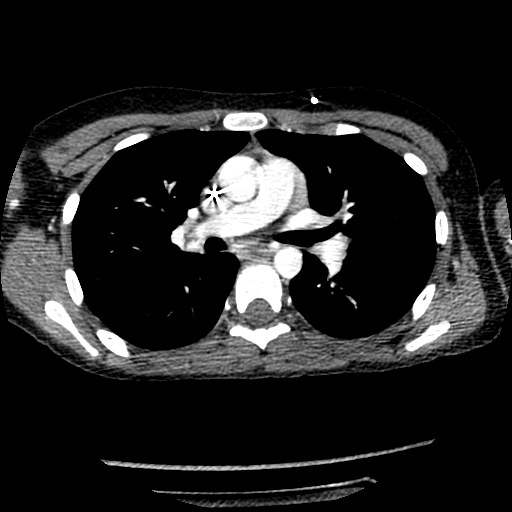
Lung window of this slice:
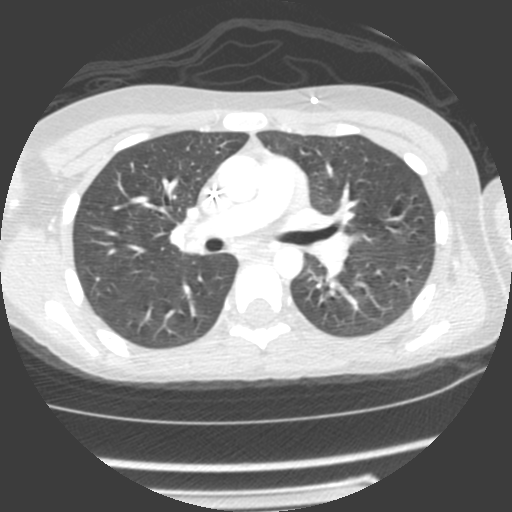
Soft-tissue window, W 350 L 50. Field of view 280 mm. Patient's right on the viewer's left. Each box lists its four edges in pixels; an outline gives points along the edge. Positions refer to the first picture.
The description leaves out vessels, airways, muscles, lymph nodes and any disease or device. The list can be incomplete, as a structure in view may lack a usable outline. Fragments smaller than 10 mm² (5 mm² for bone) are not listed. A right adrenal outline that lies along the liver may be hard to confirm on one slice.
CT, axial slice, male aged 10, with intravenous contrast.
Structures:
| Organ or tissue | Where |
|---|---|
| Spinal canal | outline (255, 300) (265, 301) (270, 306) (271, 309) (271, 320) (268, 323) (261, 326) (249, 324) (244, 317) (244, 313) (248, 305) |
| Right lung | outline (182, 130) (244, 132) (248, 135) (245, 144) (217, 167) (200, 190) (197, 202) (185, 211) (183, 220) (169, 234) (170, 242) (181, 252) (189, 254) (206, 254) (206, 242) (218, 238) (223, 243) (220, 251) (233, 255) (238, 266) (223, 307) (205, 334) (183, 345) (154, 349) (125, 339) (94, 312) (74, 265) (72, 230) (83, 193) (116, 153) (151, 138) with a hole (164, 179) (176, 181) (171, 198) (163, 186) with a hole (139, 196) (144, 196) (153, 206) (131, 200) |
| Left lung | outline (264, 130) (303, 136) (359, 134) (399, 156) (421, 178) (434, 215) (433, 264) (410, 306) (393, 322) (367, 335) (339, 337) (318, 329) (297, 308) (290, 293) (290, 283) (301, 271) (306, 253) (325, 267) (325, 279) (331, 295) (338, 289) (344, 290) (335, 278) (342, 270) (354, 237) (337, 231) (308, 245) (303, 243) (307, 231) (326, 228) (337, 222) (345, 224) (354, 215) (350, 209) (355, 202) (348, 199) (348, 190) (345, 189) (340, 206) (333, 213) (322, 213) (314, 208) (310, 203) (306, 174) (291, 159) (273, 153) (261, 143) (258, 135) |
| Esophagus | left=244, top=247, right=265, bottom=260 |
| Bones | outline (50, 300) (59, 303) (63, 307) (81, 336) (97, 351) (96, 355) (92, 355) (67, 328) (48, 316) (44, 307) (46, 302); left=63, top=194, right=79, bottom=222; outline (69, 269) (75, 274) (81, 288) (82, 297) (79, 304) (74, 302) (67, 288) (65, 273); outline (100, 330) (110, 332) (120, 338) (124, 343) (127, 355) (118, 355) (109, 349) (101, 341) (97, 334); left=115, top=134, right=145, bottom=149; outline (233, 113) (259, 113) (264, 116) (266, 122) (263, 126) (255, 129) (230, 129) (224, 125) (224, 119) (229, 114); outline (279, 323) (287, 325) (289, 327) (289, 330) (280, 333) (269, 340) (263, 348) (240, 335) (232, 335) (230, 333) (230, 330) (234, 326) (238, 325) (253, 331) (261, 328) (267, 330); outline (260, 265) (270, 267) (280, 281) (281, 305) (279, 310) (275, 311) (269, 302) (263, 297) (255, 297) (248, 303) (245, 309) (240, 312) (236, 303) (236, 284) (238, 278) (246, 269); left=336, top=124, right=358, bottom=134; left=404, top=153, right=426, bottom=173; outline (442, 322) (447, 322) (449, 324) (449, 327) (446, 331) (431, 341) (426, 342) (412, 350) (407, 349) (406, 346) (424, 333) (430, 326); outline (429, 285) (432, 285) (434, 287) (432, 298) (424, 312) (415, 318) (413, 311) (414, 303) (418, 296); outline (440, 212) (443, 212) (446, 217) (448, 228) (447, 237) (444, 243) (438, 242) (436, 238) (436, 217) |
| Skin surface | outline (138, 86) (218, 92) (277, 92) (359, 86) (403, 96) (436, 114) (457, 134) (478, 175) (500, 190) (510, 210) (510, 300) (496, 335) (477, 349) (410, 367) (374, 373) (294, 378) (118, 380) (80, 369) (56, 355) (15, 325) (1, 299) (1, 212) (20, 156) (39, 123) (76, 102) |